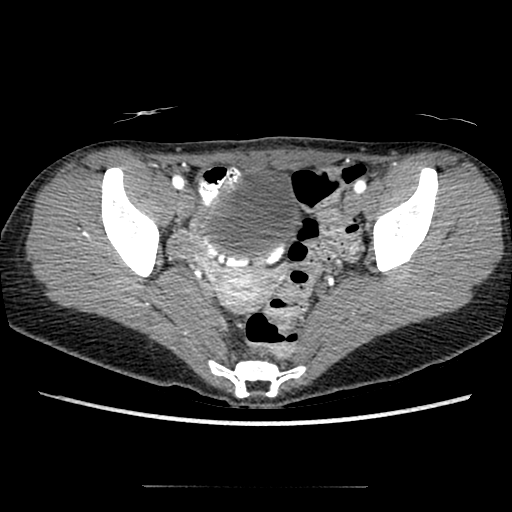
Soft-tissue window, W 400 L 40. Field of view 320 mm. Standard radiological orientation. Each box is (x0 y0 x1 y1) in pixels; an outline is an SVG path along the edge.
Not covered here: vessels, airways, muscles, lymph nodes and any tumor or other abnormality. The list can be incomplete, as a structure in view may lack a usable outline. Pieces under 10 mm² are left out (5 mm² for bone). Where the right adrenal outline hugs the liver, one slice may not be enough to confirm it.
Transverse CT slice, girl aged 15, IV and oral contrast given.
Structures:
| Structure | Location |
|---|---|
| Small intestine | outline M219 164L235 166L240 170V173L235 187L231 189L220 188L213 195L202 221V231L205 241L218 253L237 261L262 258L284 247L282 257L276 265L227 264L216 260L206 251L196 227V214L200 196L195 178L203 167Z |
| Large intestine | outline M356 161L367 163L371 170L343 190L340 206L345 215L359 216L363 220L365 252L326 272L314 289L308 312L296 327L285 329L264 306L286 271L287 247L298 227L300 212L292 173L301 168Z |
| Urinary bladder | outline M258 168L281 169L288 173L298 210L297 221L288 239L276 248L249 257H231L216 249L208 240L205 233L206 216L220 192L233 191L244 170Z |
| Rectum | outline M258 311L263 312L283 332L295 331L298 333L299 338L297 344L287 358L282 359L267 350L250 345L247 341L245 335L246 319L251 314Z |
| Uterus and cervix | outline M179 228L193 231L206 256L215 264L229 268L256 269H278L283 266L277 282L264 302L258 308L245 313L230 311L220 302L214 286L202 269L183 259L167 257L166 241L169 235Z |
| Bones | outline M110 168H118L122 172L123 187L127 198L152 220L157 228L155 262L146 276L139 275L125 263L109 240L104 228L102 182L105 173Z; outline M210 361H213L232 371L239 363L246 361L267 362L274 365L281 372H287L299 366L303 367L304 371L298 377L289 378L283 381L278 386L277 392L273 396L267 394L271 386L269 380L248 379L244 383L247 395L244 397H239L236 394L235 385L231 380L224 376L216 375L212 372L209 365Z; outline M424 168H431L437 175V191L427 232L407 261L381 271L378 268L374 251V225L381 216L413 195L420 173Z |
| Skin surface | outline M269 136L358 142H437L462 150L488 167L499 181L510 214V297L495 334L451 359L393 381L310 399L279 410L248 411L186 389L153 385L104 369L35 341L13 327L1 297V226L30 183L52 163L79 148L108 140L197 142Z |